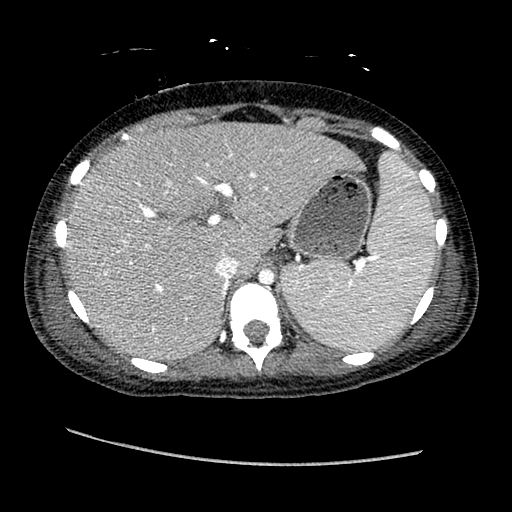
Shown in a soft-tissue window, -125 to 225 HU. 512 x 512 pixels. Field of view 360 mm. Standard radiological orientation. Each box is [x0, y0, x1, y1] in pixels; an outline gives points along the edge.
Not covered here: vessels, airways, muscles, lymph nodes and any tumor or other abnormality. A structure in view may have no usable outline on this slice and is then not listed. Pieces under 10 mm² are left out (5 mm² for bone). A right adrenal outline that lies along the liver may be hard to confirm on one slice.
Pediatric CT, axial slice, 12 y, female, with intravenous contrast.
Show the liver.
Outline 216,122 280,125 326,136 353,151 366,170 333,171 311,190 278,240 232,281 225,295 217,333 202,350 180,358 154,360 117,349 100,335 90,321 70,273 68,228 76,193 93,165 112,149 151,132.
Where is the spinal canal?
At [243, 319, 268, 341].
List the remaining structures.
Spleen: outline 383,149 394,152 411,168 431,207 435,238 431,274 404,325 383,343 365,350 331,347 315,339 295,318 284,295 282,275 289,264 305,260 330,259 356,265 366,259 368,231 378,200 380,176 377,161
Stomach: outline 338,173 350,174 360,179 369,192 370,213 362,241 359,247 347,256 332,257 311,253 292,242 294,224 311,195 326,180
Bones: [55, 221, 67, 246]; outline 71,291 78,297 81,302 88,318 87,321 81,319 72,307 68,297 68,294; [71, 161, 89, 183]; [132, 358, 166, 372]; outline 248,283 254,283 269,289 268,291 275,300 277,308 276,317 279,320 281,334 279,343 266,354 260,369 256,367 253,359 244,350 237,347 232,340 230,302 234,293 with a hole 256,317 265,320 270,326 270,331 266,336 267,342 263,348 258,350 249,344 249,336 243,329 244,324 249,319; [343, 351, 373, 365]; outline 374,128 381,129 392,136 399,144 397,148 390,147 375,138 372,135 372,130; outline 429,288 433,290 432,298 425,311 416,321 412,323 411,321 414,316 415,309 422,296; [419, 170, 435, 191]; [435, 219, 446, 244]
Skin surface: outline 220,80 279,80 341,90 392,114 434,150 461,198 473,238 479,275 473,318 453,348 387,379 337,393 287,399 124,395 77,375 47,350 28,317 24,299 24,264 32,223 54,172 83,136 126,104 157,89